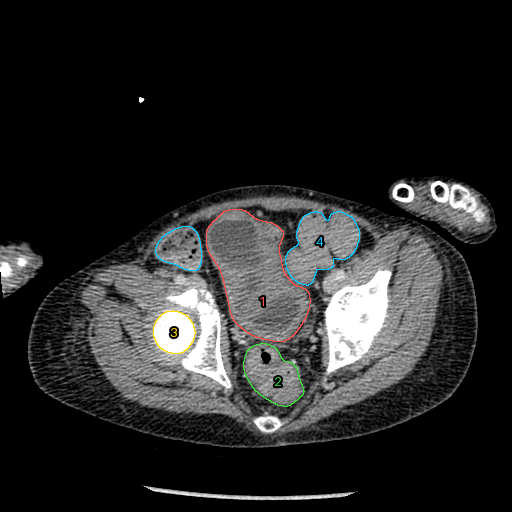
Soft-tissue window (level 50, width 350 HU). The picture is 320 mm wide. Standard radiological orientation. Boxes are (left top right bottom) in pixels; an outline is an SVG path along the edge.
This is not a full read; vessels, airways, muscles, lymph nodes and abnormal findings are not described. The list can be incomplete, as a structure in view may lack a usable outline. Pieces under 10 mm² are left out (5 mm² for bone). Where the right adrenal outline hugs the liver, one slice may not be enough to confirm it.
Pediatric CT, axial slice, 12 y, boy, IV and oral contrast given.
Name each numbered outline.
1: urinary bladder
2: rectum
3: right femoral head
4: large intestine
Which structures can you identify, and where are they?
- Right femoral head: (153 310 195 353)
- Large intestine: (155 226 201 270); outline M315 211L321 212L327 220L330 214L336 211L351 216L358 227L359 240L349 257L334 258L331 268L317 269L313 281L306 285L290 276L286 268L285 256L298 243L296 231L300 220L304 215Z
- Urinary bladder: outline M229 209L245 210L283 231L279 245L283 270L294 284L309 293L310 303L305 319L284 341L251 335L237 325L230 314L220 270L206 246L208 226Z
- Rectum: outline M260 343H266L275 347L281 357L285 361L293 363L297 369L304 391L290 405H277L260 395L251 386L244 373L243 361L246 351L251 346Z
- Other bones: (1 262 10 276); (18 258 25 265); outline M192 288L197 291V301L205 302L208 305L210 301L200 291L208 292L213 301L211 305L219 315L220 354L225 374L229 380L228 387L209 376L189 370L182 364V360L196 346L201 334L200 313L195 307L183 306L170 300L168 297L182 294Z; (255 417 280 431); outline M379 270L390 272L386 287L388 301L381 327L373 336L367 351L359 358L329 372L326 309L336 292L346 286L367 283Z; (393 184 413 202); outline M436 181L444 183L447 186L449 192L452 191V186L454 185H458L464 188L469 192L468 196L473 199L475 207L471 211H468L463 207L452 206L448 198L445 201H439L435 199L431 193V185Z; (474 212 485 221)
- Skin surface: (0 241 41 291); outline M417 176H443L469 185L488 201L495 217L494 229L486 239L462 248L477 306V336L469 367L456 389L428 411L387 429L349 439L284 447L223 448L155 437L103 421L54 399L35 381L28 362V337L43 299L63 280L164 214L219 190L261 184L308 188L387 210L391 206L392 186L401 179Z